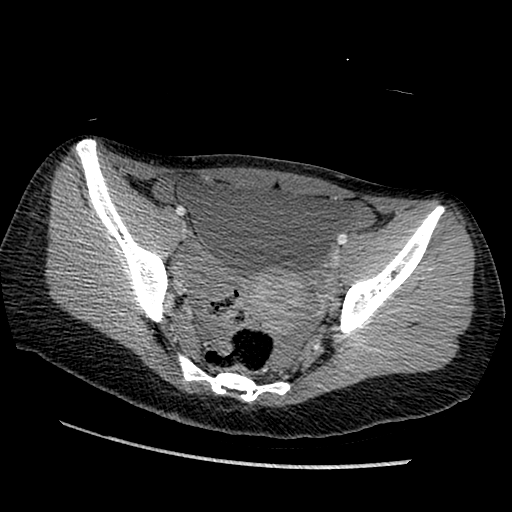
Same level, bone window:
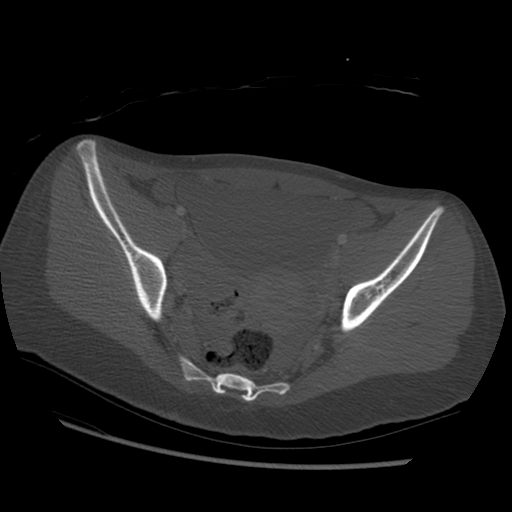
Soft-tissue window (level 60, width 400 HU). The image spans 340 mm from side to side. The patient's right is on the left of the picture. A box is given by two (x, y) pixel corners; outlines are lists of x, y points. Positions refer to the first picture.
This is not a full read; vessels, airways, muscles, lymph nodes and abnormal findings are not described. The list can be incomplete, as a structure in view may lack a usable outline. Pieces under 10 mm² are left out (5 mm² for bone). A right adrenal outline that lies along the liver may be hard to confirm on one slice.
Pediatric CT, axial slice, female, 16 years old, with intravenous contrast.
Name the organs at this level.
Urinary bladder, small intestine, rectum and uterus and cervix.
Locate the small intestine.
At (196, 286)-(247, 338).
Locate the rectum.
Outline (243, 327) (268, 333) (276, 339) (269, 366) (263, 374) (251, 377) (240, 371) (210, 369) (201, 362) (200, 356) (204, 349) (222, 348) (229, 335) (234, 330).
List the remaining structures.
Urinary bladder: outline (184, 175) (220, 184) (344, 202) (352, 208) (354, 220) (349, 228) (334, 237) (323, 259) (312, 267) (244, 271) (215, 257) (201, 242) (189, 209) (178, 197) (177, 181)
Uterus and cervix: outline (272, 270) (294, 272) (303, 279) (306, 293) (305, 313) (300, 323) (293, 328) (277, 330) (266, 327) (258, 323) (251, 314) (248, 298) (250, 281) (256, 273)
Bones: outline (83, 140) (95, 142) (99, 168) (109, 197) (129, 234) (140, 247) (155, 253) (162, 261) (167, 286) (162, 302) (162, 317) (159, 321) (152, 319) (141, 308) (124, 251) (114, 236) (108, 232) (91, 202) (85, 172) (76, 149); outline (180, 356) (183, 356) (189, 360) (196, 367) (212, 378) (215, 378) (220, 373) (227, 372) (244, 376) (250, 379) (257, 386) (284, 382) (289, 385) (289, 389) (283, 394) (271, 391) (263, 391) (251, 401) (246, 401) (241, 397) (242, 394) (247, 392) (245, 390) (230, 388) (224, 385) (220, 387) (225, 390) (225, 393) (216, 393) (207, 380) (193, 379) (188, 381) (185, 379) (179, 359); outline (438, 206) (441, 206) (443, 211) (432, 231) (425, 251) (413, 271) (358, 326) (349, 331) (340, 329) (341, 311) (348, 290) (357, 281) (377, 275) (398, 254) (417, 228)
Skin surface: outline (84, 135) (101, 136) (147, 152) (175, 157) (247, 154) (290, 160) (386, 186) (436, 190) (454, 196) (470, 212) (485, 239) (503, 297) (499, 332) (475, 386) (454, 406) (421, 419) (386, 423) (347, 435) (285, 440) (225, 435) (164, 419) (104, 393) (26, 351) (14, 338) (1, 296) (1, 235) (41, 163) (62, 143)